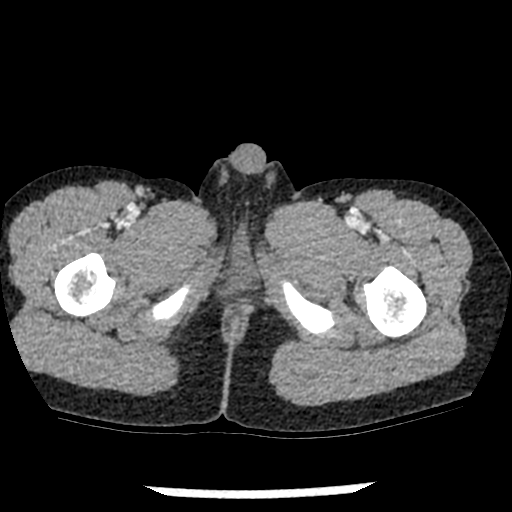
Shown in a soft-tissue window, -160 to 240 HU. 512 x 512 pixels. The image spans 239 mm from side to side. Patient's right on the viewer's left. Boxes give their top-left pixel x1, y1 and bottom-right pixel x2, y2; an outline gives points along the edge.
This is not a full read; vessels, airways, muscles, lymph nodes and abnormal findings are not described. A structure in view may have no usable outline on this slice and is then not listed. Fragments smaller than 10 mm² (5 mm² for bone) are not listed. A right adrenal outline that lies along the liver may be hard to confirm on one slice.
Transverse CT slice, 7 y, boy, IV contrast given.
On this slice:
Right proximal femur: outline [90, 254, 97, 254, 101, 258, 105, 273, 115, 283, 109, 299, 102, 307, 86, 314, 72, 313, 67, 311, 58, 301, 54, 283, 59, 272, 64, 267]; 5.8 cm²
Left proximal femur: outline [389, 267, 394, 268, 411, 281, 419, 290, 425, 302, 423, 315, 418, 323, 409, 331, 393, 336, 383, 333, 371, 320, 364, 290, 381, 272]; 6.5 cm²
Other bones: outline [183, 287, 186, 287, 188, 291, 179, 308, 168, 318, 156, 319, 153, 315, 154, 307]; outline [285, 282, 288, 282, 303, 298, 309, 302, 328, 310, 331, 313, 334, 323, 324, 332, 319, 333, 314, 333, 305, 328, 292, 313, 288, 306, 283, 290, 283, 284]
Skin surface: outline [244, 145, 262, 150, 302, 184, 342, 178, 413, 180, 450, 193, 473, 212, 510, 262, 511, 272, 510, 301, 487, 362, 468, 393, 451, 403, 379, 423, 303, 433, 266, 431, 228, 422, 179, 427, 121, 425, 71, 415, 47, 401, 20, 354, 1, 301, 1, 211, 6, 204, 36, 178, 72, 166, 107, 166, 190, 184, 197, 182, 227, 153]